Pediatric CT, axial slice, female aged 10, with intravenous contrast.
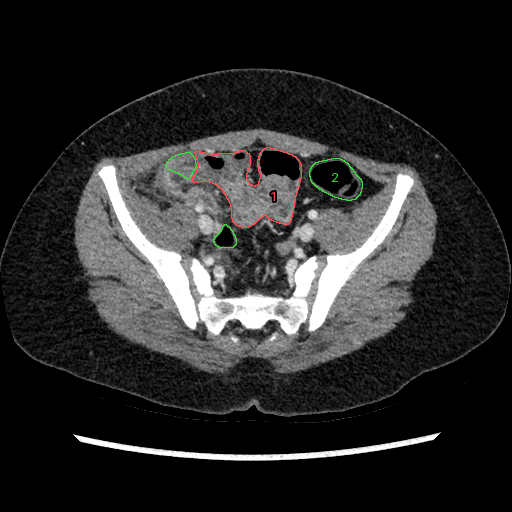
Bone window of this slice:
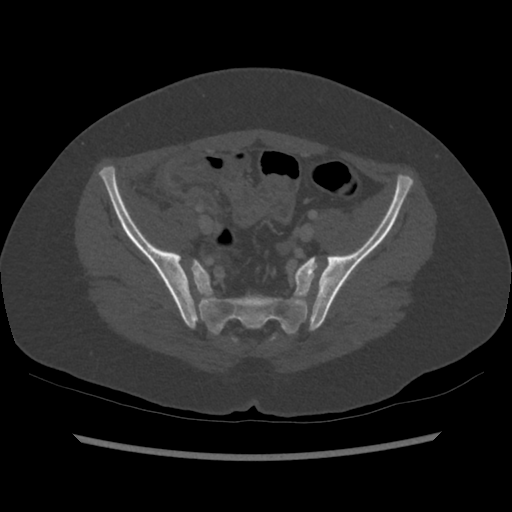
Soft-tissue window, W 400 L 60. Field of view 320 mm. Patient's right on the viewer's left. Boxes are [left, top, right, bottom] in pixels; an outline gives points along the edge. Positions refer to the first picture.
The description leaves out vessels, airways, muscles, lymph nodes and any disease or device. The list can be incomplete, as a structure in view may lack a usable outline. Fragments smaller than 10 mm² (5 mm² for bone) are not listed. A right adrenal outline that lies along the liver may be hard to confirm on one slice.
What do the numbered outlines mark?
1: small intestine
2: large intestine
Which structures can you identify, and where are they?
Large intestine at [165, 152, 196, 179]; [213, 224, 236, 247]; [309, 158, 362, 200]. Small intestine at outline 266,147 292,154 301,164 301,178 291,220 286,225 264,215 254,224 241,227 232,221 230,204 217,185 208,181 192,181 198,166 194,152 217,154 246,151 250,155 246,178 254,186 260,177 257,159. The bones are at outline 110,165 115,169 116,181 123,202 141,233 151,244 160,249 175,252 181,257 179,263 188,278 189,290 197,314 197,321 193,328 183,320 171,294 154,266 122,229 104,182 98,173 104,166; outline 314,256 317,267 304,297 307,316 294,333 287,333 277,319 268,319 260,327 252,328 247,327 237,318 232,318 228,319 215,334 200,318 198,304 204,295 198,291 193,280 190,268 194,259 207,272 212,295 219,300 243,298 249,295 280,298 285,301 294,296 296,270; outline 399,174 408,175 413,183 391,229 383,240 356,266 336,294 322,323 311,330 309,319 318,290 318,280 327,265 327,257 351,253 363,245 385,215 392,200. The skin surface is at outline 235,68 294,70 347,86 408,117 456,159 488,202 510,249 510,297 499,324 482,343 455,361 416,377 383,401 348,411 299,417 255,410 210,415 164,407 45,365 23,350 14,337 1,297 0,253 16,216 38,182 77,137 114,110 186,78.